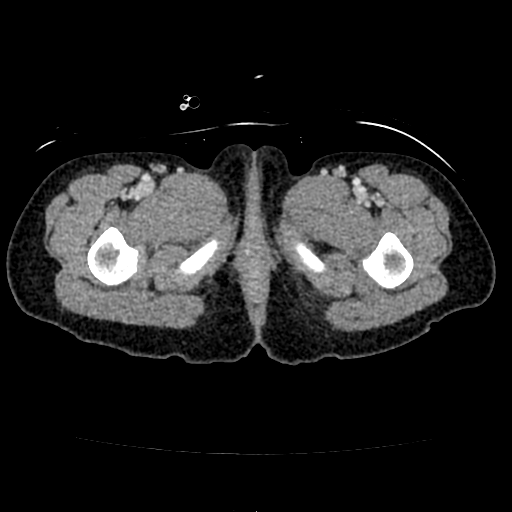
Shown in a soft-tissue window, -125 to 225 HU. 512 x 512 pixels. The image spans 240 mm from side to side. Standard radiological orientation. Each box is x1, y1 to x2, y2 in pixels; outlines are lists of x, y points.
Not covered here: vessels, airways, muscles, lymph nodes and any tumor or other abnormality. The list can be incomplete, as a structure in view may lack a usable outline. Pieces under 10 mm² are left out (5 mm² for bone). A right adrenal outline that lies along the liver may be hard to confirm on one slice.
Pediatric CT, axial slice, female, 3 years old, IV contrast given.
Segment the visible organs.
Rectum at x1=244 y1=248 x2=260 y2=279. Upper right femur at x1=87 y1=228 x2=137 y2=283. Upper left femur at x1=363 y1=232 x2=412 y2=287. Remaining bones at outline [212, 241, 216, 244, 215, 249, 203, 265, 191, 273, 183, 271, 181, 265, 198, 250]; x1=298 y1=245 x2=322 y2=271. Body surface (skin) at outline [238, 144, 274, 148, 297, 167, 346, 151, 406, 154, 432, 164, 458, 189, 485, 235, 494, 263, 491, 290, 477, 305, 442, 319, 399, 347, 365, 357, 309, 363, 284, 363, 262, 353, 222, 363, 192, 363, 130, 355, 83, 341, 31, 316, 18, 304, 4, 268, 8, 243, 28, 200, 57, 167, 83, 155, 120, 151, 158, 151, 203, 163, 225, 148].